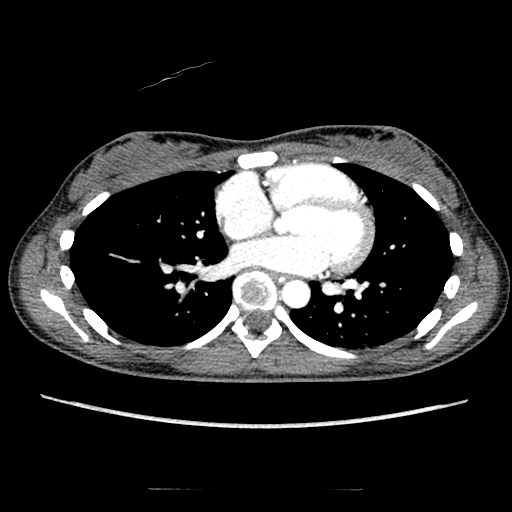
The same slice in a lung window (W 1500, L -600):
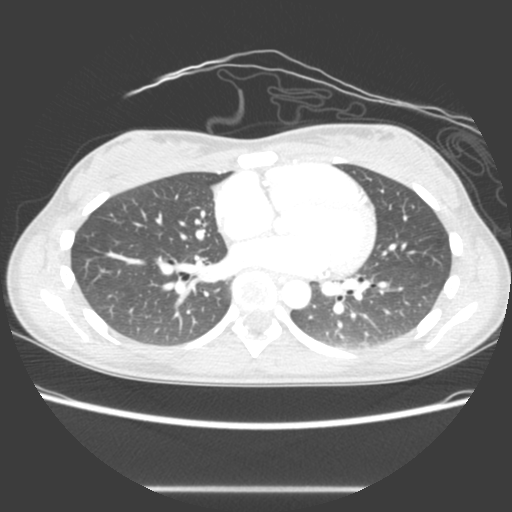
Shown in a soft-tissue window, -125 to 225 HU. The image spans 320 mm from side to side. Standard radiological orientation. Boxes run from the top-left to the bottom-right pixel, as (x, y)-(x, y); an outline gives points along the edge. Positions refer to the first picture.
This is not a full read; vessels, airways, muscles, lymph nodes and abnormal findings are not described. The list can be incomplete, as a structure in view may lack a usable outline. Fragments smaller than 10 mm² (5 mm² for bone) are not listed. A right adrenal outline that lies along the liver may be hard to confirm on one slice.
Axial CT image, girl, 15 years old, IV and oral contrast given.
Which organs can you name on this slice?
Right breast, right lung, heart, spinal canal, esophagus, left lung and left breast.
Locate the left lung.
Outline (341, 164) (366, 168) (411, 189) (435, 213) (447, 233) (451, 267) (433, 305) (414, 327) (386, 339) (350, 340) (339, 331) (343, 326) (339, 320) (335, 330) (338, 339) (317, 338) (301, 329) (290, 316) (293, 310) (301, 310) (310, 303) (314, 287) (324, 296) (334, 298) (331, 309) (339, 315) (344, 311) (344, 301) (349, 292) (359, 301) (372, 283) (370, 279) (361, 280) (358, 271) (376, 240) (374, 206) (363, 188) (339, 167) with a hole (379, 281) (389, 284) (382, 294) (377, 287).
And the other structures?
Right breast: outline (137, 131) (192, 133) (210, 141) (217, 149) (204, 154) (143, 163) (121, 169) (96, 182) (66, 209) (68, 190) (77, 167) (88, 156) (112, 140)
Right lung: outline (189, 168) (231, 172) (215, 197) (217, 222) (228, 245) (228, 253) (215, 272) (232, 279) (232, 301) (222, 319) (192, 341) (167, 348) (138, 345) (118, 336) (80, 298) (68, 264) (68, 251) (79, 222) (113, 193) (149, 178)
Heart: outline (298, 162) (320, 162) (338, 169) (362, 190) (371, 206) (375, 226) (373, 243) (359, 266) (343, 277) (311, 279) (253, 265) (229, 247) (218, 228) (216, 192) (231, 175) (243, 170)
Spinal canal: (244, 309)-(270, 333)
Esophagus: (271, 273)-(291, 288)
Left breast: outline (342, 125) (393, 127) (407, 132) (425, 144) (457, 179) (465, 202) (464, 221) (462, 222) (421, 178) (393, 161) (356, 150) (296, 140) (313, 130)
Skeleton: outline (43, 290) (61, 299) (70, 320) (86, 335) (87, 339) (83, 339) (65, 317) (51, 309) (45, 303) (41, 296) (41, 292); (60, 230)-(73, 249); (60, 266)-(73, 287); (83, 192)-(107, 214); outline (86, 309) (94, 312) (103, 321) (106, 326) (107, 333) (115, 341) (111, 341) (106, 338) (90, 325) (84, 316) (84, 310); outline (233, 305) (238, 310) (238, 316) (247, 331) (245, 337) (249, 340) (264, 339) (266, 337) (266, 330) (276, 318) (276, 310) (280, 310) (288, 316) (299, 330) (310, 338) (332, 348) (342, 350) (351, 356) (335, 357) (314, 351) (300, 341) (281, 320) (278, 321) (281, 328) (279, 335) (254, 357) (233, 330) (233, 321) (231, 321) (218, 335) (204, 344) (198, 347) (188, 346) (190, 343) (212, 330) (224, 318); (233, 271)-(276, 310); (238, 152)-(276, 168); (414, 184)-(438, 209); outline (434, 310) (438, 310) (440, 312) (438, 320) (424, 334) (418, 336) (417, 333) (419, 324) (428, 314); outline (471, 303) (476, 304) (476, 308) (473, 313) (464, 321) (457, 323) (449, 328) (434, 345) (428, 347) (427, 345) (437, 335) (440, 329) (460, 310); (444, 276)-(459, 297); (450, 233)-(462, 254)
Outer skin contour: outline (329, 124) (392, 126) (426, 144) (457, 177) (510, 265) (510, 298) (501, 320) (480, 343) (450, 364) (408, 379) (346, 385) (203, 385) (151, 381) (107, 373) (64, 357) (36, 339) (20, 321) (8, 289) (12, 254) (25, 231) (67, 176) (104, 144) (124, 134) (144, 130) (174, 130) (254, 140)